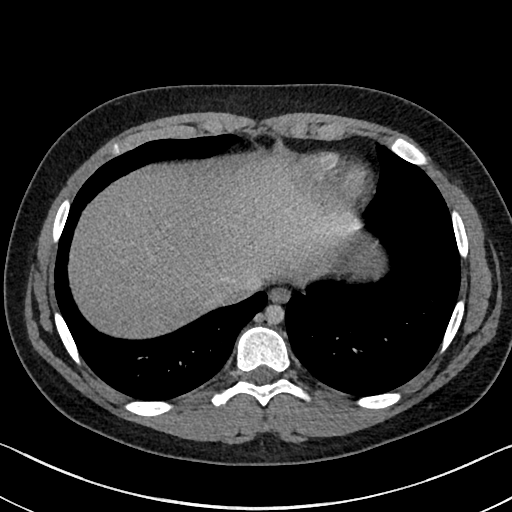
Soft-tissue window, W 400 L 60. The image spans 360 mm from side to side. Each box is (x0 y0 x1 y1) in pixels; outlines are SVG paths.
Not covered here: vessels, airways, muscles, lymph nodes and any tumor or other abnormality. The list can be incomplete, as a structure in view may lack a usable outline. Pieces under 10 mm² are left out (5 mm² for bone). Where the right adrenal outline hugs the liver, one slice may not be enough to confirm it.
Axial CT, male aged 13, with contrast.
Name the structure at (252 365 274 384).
Spinal canal.
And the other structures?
Right lung: outline M225 134L237 140L218 153L208 157L157 159L110 181L85 204L73 228L65 265L71 298L84 320L111 338H159L209 312L242 302L257 292H263L267 298L262 308L240 329L224 363L208 379L184 393L165 399L133 397L107 383L86 362L60 310L54 272L58 245L70 208L85 182L100 167L147 142Z; about 71.0 cm² on this slice
Left lung: outline M379 146L422 170L441 195L449 213L459 257V286L441 340L423 368L392 389L357 395L321 381L298 358L286 328V307L294 295L306 296L308 289L315 284L330 282L352 287L373 286L391 274L394 263L390 248L368 226L366 214L380 191L378 183L382 164L378 158Z with a hole M352 346L363 351L357 356L351 350Z; about 114.8 cm² on this slice
Heart: outline M318 149L349 151L368 161L373 169L374 184L371 196L364 205L354 211H349L322 199L307 186L300 175L299 161L304 153Z; about 17.7 cm² on this slice
Esophagus: (269 287 290 302); about 1.5 cm² on this slice
Liver: outline M268 149L296 152L299 157L297 174L313 196L334 208L361 216L365 230L380 241L385 251L388 265L382 277L373 282L318 278L301 288L286 281H277L237 302L212 309L185 325L139 339L103 333L85 318L71 292L68 258L78 221L98 194L145 166Z; about 196.6 cm² on this slice
Skeleton: outline M65 201H67L69 205L67 216L61 232L58 238L55 240L53 236L54 220L57 211Z; outline M56 314H58L62 318L69 331L75 345L78 361H76L71 356L62 341L56 326Z; (126 402 170 416); outline M281 379H284L299 388L307 396V398L286 391H281L273 395L263 405L255 396L248 393L239 392L232 395L224 403H221L219 405H215L212 401V399L216 395L223 393L241 381L253 384L255 386H264L267 384H274Z; (238 327 289 371); (359 394 399 408); outline M398 139H401L412 145L423 156L424 162L414 163L400 156L394 151L392 149V146Z; outline M459 302L463 304L462 316L452 339L443 350L442 348L444 343V336L450 319L452 317V314Z; outline M454 212L461 219L467 238V253L464 256L460 252L456 240L452 218Z
Outer skin contour: outline M186 84H345L370 88L417 104L442 120L466 142L488 172L511 214V351L491 386L475 404L441 423L347 457L301 465L249 466L172 459L123 445L74 422L44 396L18 357L1 305V273L24 194L50 147L89 111L131 92Z